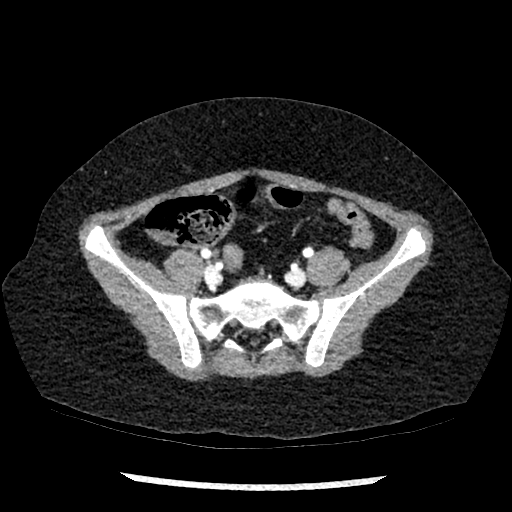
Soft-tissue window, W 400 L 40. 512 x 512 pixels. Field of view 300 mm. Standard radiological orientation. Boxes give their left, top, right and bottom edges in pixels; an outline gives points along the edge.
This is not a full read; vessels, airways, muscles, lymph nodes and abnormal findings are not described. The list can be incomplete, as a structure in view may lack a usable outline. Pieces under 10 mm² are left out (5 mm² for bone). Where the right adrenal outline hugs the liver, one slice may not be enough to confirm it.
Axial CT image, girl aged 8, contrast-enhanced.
Outlined structures:
- Large intestine: outline (208, 193) (224, 196) (235, 208) (233, 225) (214, 245) (193, 249) (180, 248) (160, 243) (143, 231) (142, 218) (160, 201) (173, 196); outline (229, 240) (236, 242) (241, 247) (244, 253) (243, 265) (238, 272) (228, 271) (222, 258) (222, 247); outline (269, 183) (302, 191) (305, 194) (303, 202) (300, 206) (295, 209) (281, 209) (273, 207) (269, 204) (263, 195) (264, 189) (266, 185); outline (332, 196) (354, 203) (365, 213) (376, 233) (376, 240) (371, 248) (362, 250) (349, 245) (351, 233) (350, 227) (338, 219) (332, 217) (326, 210) (325, 204)
- Small intestine: outline (250, 179) (255, 180) (259, 185) (258, 198) (255, 202) (250, 205) (241, 205) (234, 200) (234, 192) (238, 186)
- Bones: outline (96, 226) (103, 230) (106, 239) (123, 264) (146, 285) (160, 293) (182, 295) (185, 298) (188, 321) (197, 339) (201, 358) (196, 366) (187, 366) (182, 361) (176, 335) (153, 298) (137, 282) (133, 282) (130, 276) (119, 267) (86, 248) (86, 239); outline (255, 282) (271, 284) (302, 301) (316, 301) (319, 308) (317, 319) (296, 340) (289, 337) (275, 317) (259, 327) (249, 327) (233, 317) (226, 321) (211, 339) (196, 327) (190, 315) (192, 298) (215, 298) (238, 286); left=225, top=340, right=241, bottom=351; left=264, top=338, right=281, bottom=350; outline (412, 228) (420, 233) (425, 243) (425, 249) (387, 271) (367, 287) (362, 295) (358, 295) (333, 331) (322, 363) (316, 366) (309, 364) (306, 361) (307, 347) (322, 316) (323, 301) (326, 298) (345, 296) (379, 274) (393, 259) (404, 242) (407, 233)
- Skin surface: outline (241, 96) (302, 100) (360, 116) (409, 148) (466, 205) (493, 256) (510, 276) (510, 298) (483, 371) (462, 401) (394, 425) (313, 439) (280, 440) (215, 433) (159, 433) (80, 413) (52, 401) (40, 391) (16, 343) (1, 297) (1, 282) (28, 250) (49, 198) (100, 149) (135, 124) (181, 106)